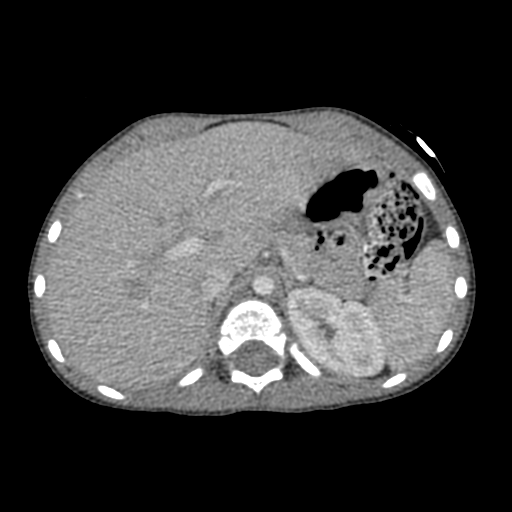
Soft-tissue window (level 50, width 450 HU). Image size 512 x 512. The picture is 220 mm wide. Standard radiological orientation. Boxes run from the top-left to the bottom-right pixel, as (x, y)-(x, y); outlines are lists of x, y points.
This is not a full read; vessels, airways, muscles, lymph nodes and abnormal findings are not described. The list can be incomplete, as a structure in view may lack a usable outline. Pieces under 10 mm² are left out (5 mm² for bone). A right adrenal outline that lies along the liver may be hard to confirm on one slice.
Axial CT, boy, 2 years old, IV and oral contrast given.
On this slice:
[{"structure": "spinal canal", "location": ["outline (253, 340) (258, 340) (265, 343) (271, 349) (273, 356) (270, 367) (265, 372) (259, 375) (251, 375) (242, 371) (236, 364) (235, 360) (235, 355) (238, 348) (242, 344)"]},
{"structure": "liver", "location": ["outline (238, 122) (269, 123) (309, 134) (337, 148) (344, 161) (297, 202) (261, 249) (227, 282) (209, 310) (199, 347) (184, 369) (165, 381) (135, 386) (111, 383) (92, 375) (69, 355) (54, 329) (50, 314) (50, 263) (70, 217) (93, 183) (116, 161) (152, 146)"]},
{"structure": "spleen", "location": ["outline (437, 237) (446, 244) (452, 262) (453, 295) (449, 315) (431, 349) (411, 366) (395, 369) (388, 358) (380, 329) (380, 316) (406, 299) (410, 292) (413, 262)"]},
{"structure": "stomach", "location": ["outline (370, 160) (383, 166) (385, 182) (378, 197) (368, 209) (352, 219) (322, 225) (309, 231) (297, 231) (293, 227) (292, 216) (312, 191) (346, 166)"]},
{"structure": "pancreas", "location": ["outline (282, 232) (296, 234) (305, 238) (314, 256) (359, 275) (365, 285) (365, 296) (363, 298) (347, 297) (315, 281) (296, 276) (290, 269) (282, 252) (279, 242) (279, 236)"]},
{"structure": "large intestine", "location": ["outline (390, 168) (413, 181) (438, 227) (437, 234) (425, 240) (412, 256) (407, 267) (405, 291) (395, 301) (376, 294) (355, 268) (316, 254) (312, 244) (312, 236) (318, 230) (340, 227) (365, 215) (384, 192)"]},
{"structure": "left kidney", "location": ["outline (308, 286) (333, 294) (342, 302) (359, 302) (373, 314) (384, 347) (383, 366) (377, 373) (361, 377) (346, 375) (320, 364) (308, 352) (292, 327) (287, 309) (288, 294)"]},
{"structure": "bones", "location": ["(34, 275)-(45, 296)", "(48, 221)-(61, 242)", "(48, 340)-(64, 361)", "(98, 385)-(123, 399)", "(180, 368)-(202, 385)", "outline (248, 300) (255, 300) (268, 305) (279, 320) (281, 324) (280, 329) (286, 338) (282, 355) (263, 340) (255, 338) (243, 341) (228, 354) (225, 354) (220, 348) (218, 342) (222, 337) (221, 327) (224, 321) (233, 308)", "outline (274, 368) (279, 369) (282, 375) (281, 378) (268, 382) (259, 391) (256, 391) (244, 383) (234, 382) (231, 379) (232, 372) (234, 370) (243, 372) (252, 377) (259, 377)", "(290, 344)-(319, 376)", "(383, 373)-(405, 387)", "(413, 173)-(435, 199)", "(437, 330)-(452, 351)", "(446, 226)-(458, 247)", "(455, 277)-(466, 297)"]},
{"structure": "skin surface", "location": ["outline (310, 107) (349, 110) (382, 126) (427, 160) (447, 192) (469, 243) (475, 280) (471, 320) (450, 361) (428, 381) (402, 395) (372, 403) (305, 412) (246, 411) (196, 416) (136, 411) (95, 403) (65, 385) (46, 362) (33, 332) (28, 303) (28, 271) (46, 215) (78, 167) (119, 131) (148, 116) (170, 112) (257, 113)"]}]